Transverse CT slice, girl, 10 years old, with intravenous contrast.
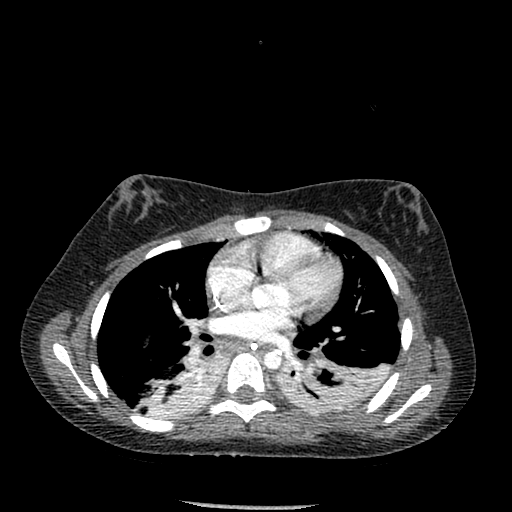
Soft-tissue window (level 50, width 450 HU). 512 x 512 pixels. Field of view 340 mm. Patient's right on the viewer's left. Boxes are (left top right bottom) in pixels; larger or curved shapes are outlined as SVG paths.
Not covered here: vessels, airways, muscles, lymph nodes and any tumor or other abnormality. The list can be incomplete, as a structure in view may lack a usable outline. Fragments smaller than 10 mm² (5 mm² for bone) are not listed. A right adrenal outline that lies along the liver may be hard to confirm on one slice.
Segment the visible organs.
- Spinal canal: (235 386 255 403)
- Right lung: outline M210 242L216 244L217 249L205 269L203 284L207 314L200 318L187 317L178 303L173 298L171 300L179 325L189 332V337L182 342L187 350L176 364L170 365L158 377L145 381L137 400L129 405L109 385L98 360V334L110 297L120 281L145 261L165 252Z; 49.3 cm²
- Left lung: outline M336 236L356 244L375 263L387 283L397 311L399 333V349L391 363L381 361L371 367L337 363L323 351L330 341L328 336L310 349L294 343L301 332L318 323L340 299L344 264L340 255L326 242Z with a hole M360 296L362 300L358 310L354 312V305Z with a hole M332 325L342 328L340 334L346 336L344 340L337 342L333 339Z; 31.5 cm²
- Heart: outline M282 230L314 238L336 255L342 267L337 299L318 320L285 335L248 338L224 331L213 320L208 306L206 273L211 260L223 246L234 240Z; 52.6 cm²
- Esophagus: (244 341 263 353)
- Right breast: outline M135 174L220 188L228 192L230 204L221 216L144 243L84 279H65L61 263L69 245L115 188Z; 40.1 cm²
- Left breast: outline M355 179L398 180L413 185L422 194L445 240L447 263L441 274L429 278L418 276L366 231L334 217L295 208L290 203V194L295 189Z; 36.4 cm²
- Bones: outline M56 343L62 346L67 352L73 370L84 385L95 394V400H93L84 392L72 371L56 357L53 350V346Z; outline M106 293L108 295V299L101 318V322L95 336H92V317L99 301Z; outline M93 364L99 369L104 379L107 392L106 396L100 392L94 381L91 372V367Z; (132 415 171 431); outline M175 240H178L180 242L181 245L179 247L167 249L150 257L146 256L149 251L153 248Z; outline M228 399L239 404H252L261 400H265L271 404L274 407V409L260 411L248 421L244 420L232 411H221L218 413H213L211 411L210 408L212 406Z; (227 354 263 392); (235 217 270 234); (324 223 343 234); outline M394 375H397V379L391 393L377 408L373 411H368V407L372 400Z; outline M378 257L381 258L391 270L398 287L396 293L390 287L384 273L380 268L376 259Z; outline M427 384L431 388L426 396L409 405L396 419L390 422L385 421V419L388 416L400 409L417 390Z; (402 319 412 347)
- Skin surface: outline M139 174L168 176L241 192H276L362 178L396 180L416 188L429 204L443 232L473 339L475 380L459 410L429 439L397 453L365 459L152 455L115 447L74 426L49 404L30 376L20 350L22 325L38 289L75 235L122 181Z